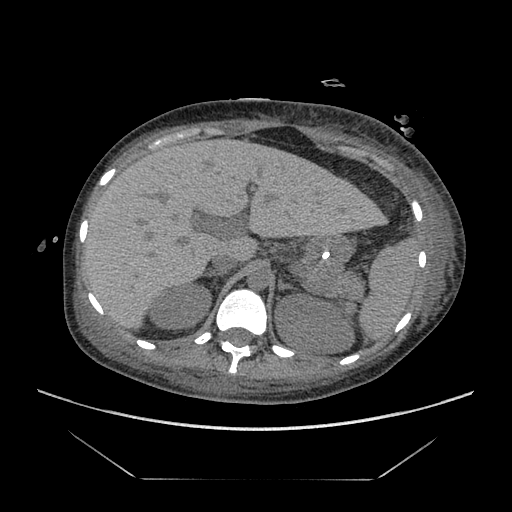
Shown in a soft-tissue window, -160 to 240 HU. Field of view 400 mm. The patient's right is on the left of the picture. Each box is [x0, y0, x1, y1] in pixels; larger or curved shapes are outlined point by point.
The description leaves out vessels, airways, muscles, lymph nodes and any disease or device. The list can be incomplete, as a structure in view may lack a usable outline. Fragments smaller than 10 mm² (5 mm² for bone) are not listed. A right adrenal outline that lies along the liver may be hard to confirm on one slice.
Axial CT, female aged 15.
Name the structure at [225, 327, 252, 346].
Spinal canal.
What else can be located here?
- Liver: outline 212,140 260,144 312,162 362,192 387,222 314,235 267,236 250,230 246,209 231,217 194,211 190,216 194,231 223,242 246,236 255,242 254,252 243,261 226,253 216,253 194,279 166,286 154,294 139,327 122,327 106,313 88,277 87,240 94,210 109,186 139,160 165,148; 175.4 cm²
- Spleen: outline 411,237 416,242 416,263 409,298 388,330 378,338 371,339 360,327 359,313 370,291 372,263 382,249; 23.2 cm²
- Stomach: [305, 233, 353, 272]; 9.2 cm²
- Pancreas: outline 300,258 303,258 312,270 319,273 332,273 346,269 361,275 365,285 365,292 362,299 357,303 357,310 353,315 346,313 346,300 344,298 317,295 311,293 300,284 287,270 289,264; 12.7 cm²
- Left adrenal gland: [277, 277, 300, 290]
- Right kidney: [149, 284, 211, 330]; 13.5 cm²
- Left kidney: outline 291,294 319,298 343,312 353,328 354,339 351,346 338,352 313,353 287,344 276,328 274,311 276,304; 22.9 cm²
- Bones: [80, 222, 87, 240]; [89, 294, 102, 312]; [100, 170, 113, 184]; [138, 340, 153, 349]; [196, 333, 209, 343]; [217, 290, 265, 333]; outline 225,342 228,342 233,346 239,348 246,346 249,349 249,354 242,356 238,360 235,371 233,372 230,371 232,363 232,354 228,351 225,351 222,348 222,345; [273, 346, 292, 357]; [341, 356, 357, 363]; [396, 314, 409, 330]; [413, 203, 421, 219]; [418, 253, 425, 266]
- Skin surface: outline 240,98 323,104 392,124 403,122 414,145 435,170 455,205 465,240 463,274 455,298 438,324 404,357 372,381 303,403 248,405 209,401 163,391 116,373 87,355 70,332 64,312 64,235 80,191 96,165 119,140 161,114 190,104